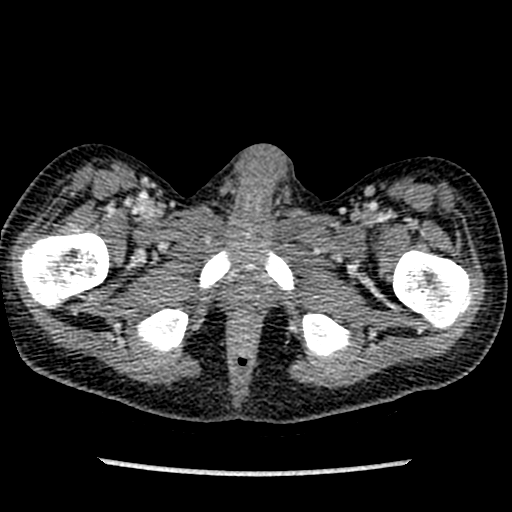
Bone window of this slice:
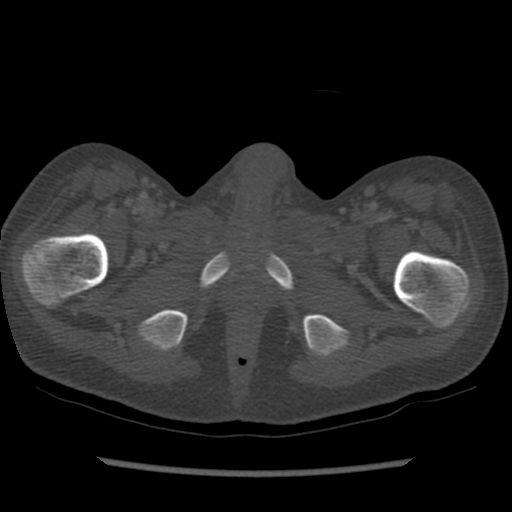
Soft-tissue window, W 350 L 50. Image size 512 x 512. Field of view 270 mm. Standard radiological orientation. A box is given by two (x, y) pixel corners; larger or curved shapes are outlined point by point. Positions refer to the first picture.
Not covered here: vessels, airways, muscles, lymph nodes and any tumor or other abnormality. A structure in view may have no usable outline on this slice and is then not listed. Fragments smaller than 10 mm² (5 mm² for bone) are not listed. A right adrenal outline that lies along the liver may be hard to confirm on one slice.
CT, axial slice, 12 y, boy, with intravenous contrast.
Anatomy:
The right proximal femur is at outline (89, 233) (98, 236) (107, 250) (108, 270) (105, 278) (92, 287) (68, 296) (54, 309) (42, 307) (33, 298) (24, 281) (21, 267) (23, 255) (38, 240). Rectum: outline (239, 311) (250, 312) (255, 317) (253, 329) (250, 334) (244, 339) (236, 338) (231, 327) (231, 318) (236, 312). Prostate: outline (241, 279) (251, 281) (256, 288) (255, 299) (246, 304) (237, 303) (233, 300) (231, 296) (232, 285). Left proximal femur: outline (411, 251) (444, 258) (465, 272) (470, 283) (469, 298) (450, 325) (435, 326) (403, 303) (394, 292) (393, 276) (396, 266) (400, 259). The other bones are at outline (163, 309) (178, 309) (187, 315) (187, 323) (181, 341) (176, 346) (173, 346) (167, 350) (161, 350) (154, 346) (153, 347) (150, 342) (143, 339) (143, 337) (139, 334) (138, 327) (144, 320); outline (220, 252) (225, 252) (227, 260) (229, 262) (229, 267) (227, 271) (219, 279) (209, 286) (202, 287) (200, 285) (200, 277) (204, 266) (209, 260); outline (270, 252) (282, 259) (290, 270) (293, 282) (293, 287) (291, 289) (282, 288) (268, 274) (266, 265) (268, 263); outline (308, 314) (322, 314) (345, 329) (348, 332) (346, 334) (348, 342) (347, 344) (327, 355) (319, 355) (311, 350) (308, 347) (304, 337) (302, 324) (304, 316). Skin surface: outline (84, 144) (104, 144) (122, 150) (182, 192) (197, 189) (240, 151) (257, 144) (268, 144) (281, 150) (300, 180) (322, 196) (335, 195) (366, 174) (400, 160) (437, 157) (453, 162) (467, 171) (485, 192) (495, 213) (509, 264) (510, 297) (497, 335) (477, 366) (450, 385) (349, 413) (287, 425) (243, 421) (196, 423) (167, 419) (49, 379) (23, 359) (1, 300) (1, 223) (49, 162) (61, 153).